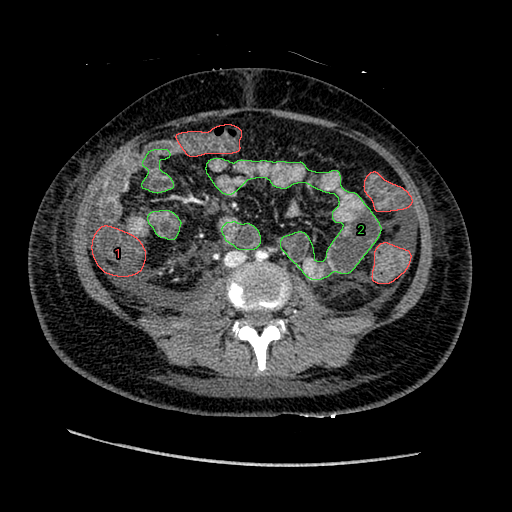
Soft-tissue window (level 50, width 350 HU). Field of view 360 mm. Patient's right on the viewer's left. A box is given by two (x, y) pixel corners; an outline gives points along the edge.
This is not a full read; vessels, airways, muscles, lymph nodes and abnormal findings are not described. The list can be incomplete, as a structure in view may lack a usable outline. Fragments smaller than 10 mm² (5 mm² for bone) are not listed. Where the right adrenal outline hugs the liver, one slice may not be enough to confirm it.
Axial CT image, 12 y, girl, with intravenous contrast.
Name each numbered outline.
1: large intestine
2: small intestine
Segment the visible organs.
Small intestine: (141, 149)-(173, 193); (147, 210)-(181, 239); outline (213, 158) (233, 163) (241, 159) (300, 161) (316, 172) (337, 170) (341, 186) (361, 198) (379, 222) (380, 233) (350, 272) (334, 271) (321, 279) (311, 279) (281, 249) (280, 240) (294, 232) (304, 232) (312, 244) (314, 259) (322, 261) (343, 225) (332, 218) (338, 198) (305, 182) (286, 188) (276, 187) (265, 177) (248, 179) (233, 193) (225, 194) (206, 173) (206, 163); (221, 221)-(260, 249). Large intestine at (91, 225)-(145, 276); (175, 124)-(241, 156); (363, 171)-(412, 211); (371, 242)-(411, 283). Bones: (230, 284)-(242, 305); outline (236, 322) (238, 328) (241, 328) (246, 325) (249, 326) (255, 331) (259, 337) (262, 335) (265, 328) (270, 325) (274, 325) (279, 330) (279, 338) (276, 340) (271, 340) (267, 345) (264, 369) (259, 369) (253, 346) (246, 339) (240, 339) (237, 332) (233, 328); (262, 302)-(272, 307). Skin surface: outline (220, 68) (288, 70) (317, 78) (350, 93) (404, 134) (429, 160) (449, 188) (469, 238) (469, 302) (450, 355) (432, 377) (413, 391) (380, 407) (332, 413) (326, 417) (191, 415) (139, 403) (96, 385) (67, 366) (46, 340) (30, 293) (28, 246) (34, 218) (51, 182) (91, 136) (135, 100) (175, 78).